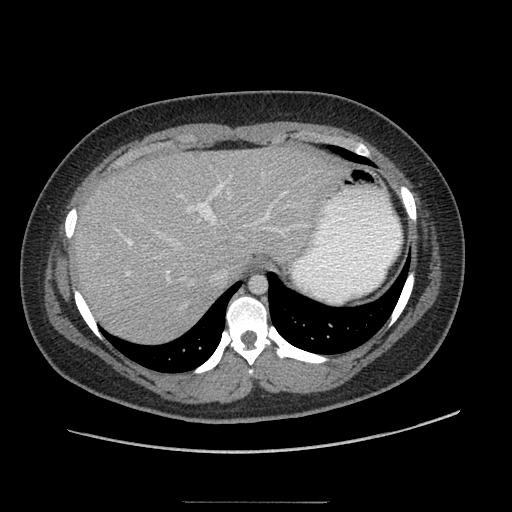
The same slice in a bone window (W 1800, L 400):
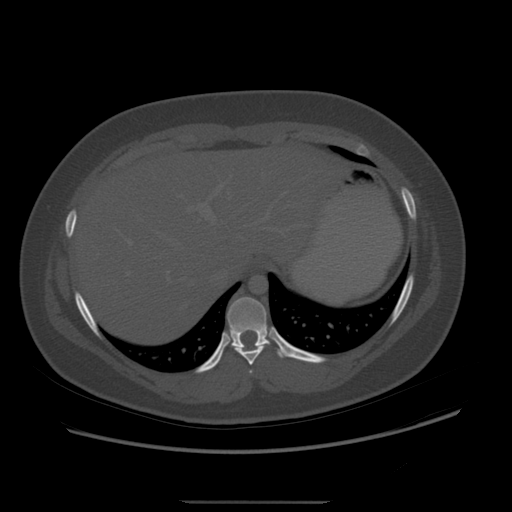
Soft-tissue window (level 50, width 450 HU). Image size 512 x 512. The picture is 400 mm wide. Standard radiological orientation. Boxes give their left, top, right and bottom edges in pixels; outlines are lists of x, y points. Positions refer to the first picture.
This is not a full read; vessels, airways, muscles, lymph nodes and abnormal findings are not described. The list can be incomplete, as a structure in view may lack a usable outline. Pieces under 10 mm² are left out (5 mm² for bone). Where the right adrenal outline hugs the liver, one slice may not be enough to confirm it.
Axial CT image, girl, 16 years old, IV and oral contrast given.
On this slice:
Liver: outline (266, 147) (296, 148) (342, 166) (324, 188) (299, 249) (283, 262) (268, 253) (254, 254) (245, 264) (241, 276) (188, 330) (174, 339) (158, 344) (141, 344) (118, 337) (104, 328) (82, 287) (75, 255) (78, 220) (95, 191) (119, 172) (156, 158) (190, 152)
Right lung: outline (233, 286) (237, 287) (225, 306) (219, 341) (212, 353) (192, 369) (186, 371) (152, 369) (125, 355) (107, 338) (112, 336) (137, 346) (161, 346) (173, 342) (194, 327) (212, 305)
Vertebral canal: left=241, top=331, right=256, bottom=345
Esophagus: left=248, top=261, right=266, bottom=273
Left lung: outline (404, 269) (407, 274) (389, 316) (369, 338) (356, 347) (337, 353) (309, 351) (285, 339) (272, 322) (268, 301) (270, 273) (289, 290) (314, 302) (332, 308) (356, 308) (381, 298); outline (334, 147) (342, 148) (358, 156) (362, 156) (367, 161) (361, 163) (358, 161) (348, 159) (336, 152) (333, 149)
Stomach: outline (351, 167) (369, 169) (382, 180) (403, 227) (403, 244) (379, 286) (366, 295) (332, 306) (299, 290) (290, 280) (288, 262) (306, 245) (325, 192) (343, 171)
Bone: left=65, top=210, right=77, bottom=237; outline (76, 292) (79, 293) (85, 301) (95, 321) (96, 329) (99, 334) (98, 336) (88, 325) (80, 313) (75, 300); outline (242, 297) (253, 298) (263, 306) (266, 312) (265, 322) (268, 329) (273, 327) (292, 346) (321, 356) (324, 360) (313, 363) (287, 356) (280, 357) (277, 353) (279, 346) (267, 336) (269, 343) (264, 345) (253, 363) (250, 364) (234, 349) (230, 339) (224, 347) (219, 361) (211, 369) (197, 372) (196, 370) (211, 357) (218, 347) (222, 334) (224, 332) (228, 335) (230, 333) (227, 318) (228, 310) (235, 300) with a hole (246, 330) (254, 331) (257, 335) (255, 347) (251, 350) (247, 350) (240, 339) (240, 335); left=356, top=144, right=368, bottom=155; outline (410, 275) (413, 278) (413, 283) (409, 297) (399, 315) (392, 323) (390, 323) (392, 320) (394, 309) (404, 285); left=401, top=187, right=415, bottom=219
Body surface (skin): outline (249, 90) (303, 90) (353, 100) (399, 126) (433, 161) (457, 205) (465, 245) (461, 294) (441, 344) (422, 368) (386, 391) (322, 413) (257, 423) (213, 425) (162, 417) (109, 401) (67, 380) (51, 366) (37, 346) (26, 321) (20, 291) (22, 241) (34, 205) (48, 179) (88, 133) (117, 114) (172, 98)